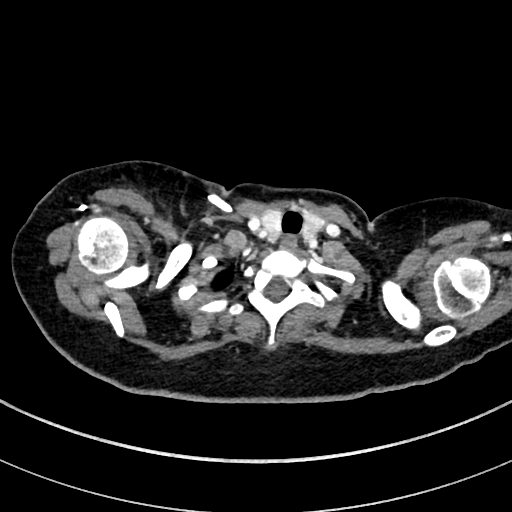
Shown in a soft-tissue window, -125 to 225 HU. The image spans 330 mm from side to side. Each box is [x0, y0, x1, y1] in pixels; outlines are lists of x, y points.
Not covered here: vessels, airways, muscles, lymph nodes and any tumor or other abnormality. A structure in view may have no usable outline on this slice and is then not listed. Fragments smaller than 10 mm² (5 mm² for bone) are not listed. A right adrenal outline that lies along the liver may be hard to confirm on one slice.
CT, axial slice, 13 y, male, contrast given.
Structures:
- Right lung: [215, 272, 230, 287]
- Spinal canal: [267, 280, 287, 300]
- Esophagus: [280, 236, 297, 251]
- Bones: [78, 218, 127, 273]; outline 108,302 114,304 119,312 123,327 122,335 119,335 116,332 104,311 104,307; [106, 265, 147, 288]; outline 181,244 188,244 191,248 191,253 188,260 165,285 160,288 156,287 158,277 164,269 170,254 177,246; [178, 285, 196, 300]; [201, 300, 225, 311]; [202, 256, 216, 268]; [230, 305, 241, 313]; [245, 268, 252, 275]; outline 278,251 286,251 300,261 304,260 305,265 293,276 273,274 260,290 260,293 267,300 277,304 291,293 292,285 298,280 305,284 312,292 318,294 323,299 323,305 303,301 285,311 276,322 273,341 270,343 270,323 251,303 248,296 256,288 254,280 262,267 262,262 270,254; outline 312,259 320,265 340,271 349,272 354,277 353,281 349,282 340,277 328,273 311,271 308,268 308,265; [317, 282, 335, 299]; outline 387,282 392,282 396,284 399,287 402,295 418,310 419,319 418,324 415,327 408,327 398,322 386,307 383,297 383,286; [424, 326, 455, 345]; outline 459,258 477,260 488,269 489,289 483,300 482,308 474,314 465,313 458,315 451,310 447,313 438,305 438,296 434,287 434,275 443,262 449,262 450,265 454,265
- Skin surface: outline 128,160 167,164 225,186 256,182 326,189 346,196 369,214 446,196 510,208 510,345 434,383 321,403 204,403 129,393 97,379 66,359 44,336 17,289 11,254 14,240 34,207 61,180 80,170